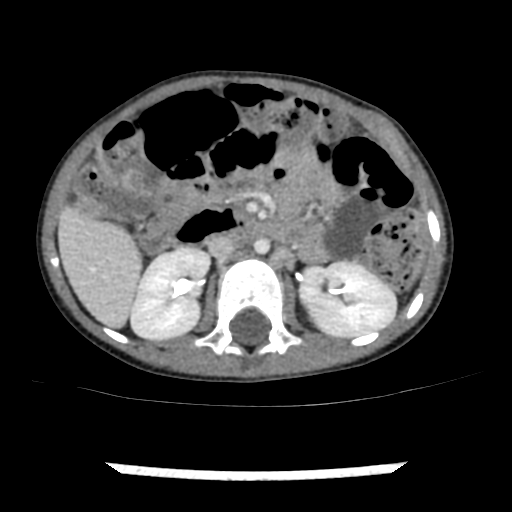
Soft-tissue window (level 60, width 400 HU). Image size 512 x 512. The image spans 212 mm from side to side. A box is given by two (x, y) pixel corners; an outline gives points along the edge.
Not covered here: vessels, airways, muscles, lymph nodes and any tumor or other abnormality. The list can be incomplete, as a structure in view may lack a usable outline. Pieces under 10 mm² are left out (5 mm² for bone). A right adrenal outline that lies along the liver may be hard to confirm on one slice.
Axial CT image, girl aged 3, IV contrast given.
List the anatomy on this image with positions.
Vertebral canal: (230, 306)-(270, 344)
Liver: outline (64, 206) (118, 226) (131, 236) (139, 250) (140, 267) (131, 305) (118, 328) (105, 325) (89, 311) (66, 274) (58, 245) (58, 217)
Duodenum: (173, 206)-(269, 244)
Small bowel: outline (239, 127) (256, 134) (276, 130) (279, 143) (287, 147) (306, 144) (310, 140) (334, 144) (350, 136) (370, 136) (387, 148) (413, 182) (415, 197) (411, 203) (376, 217) (367, 226) (355, 257) (350, 259) (327, 263) (302, 261) (292, 248) (271, 240) (269, 218) (277, 202) (272, 192) (260, 192) (237, 206) (225, 203) (192, 209) (171, 229) (170, 245) (151, 257) (147, 255) (140, 246) (139, 237) (158, 212) (156, 193) (161, 177) (177, 164) (204, 153)
Large bowel: outline (225, 80) (266, 84) (319, 100) (345, 112) (350, 126) (333, 142) (310, 137) (301, 143) (287, 145) (280, 141) (278, 129) (272, 128) (263, 133) (254, 131) (243, 123) (238, 113) (238, 123) (229, 134) (159, 173) (154, 193) (155, 212) (150, 217) (133, 225) (123, 225) (86, 213) (70, 203) (67, 196) (70, 184) (112, 124) (131, 115) (137, 118) (148, 106) (182, 90) (200, 87) (219, 93) (216, 84); outline (407, 207) (417, 208) (423, 217) (427, 229) (427, 249) (420, 279) (410, 290) (401, 293) (381, 275) (361, 262) (358, 255) (372, 223)
Right kidney: outline (177, 246) (197, 248) (209, 256) (207, 271) (199, 281) (202, 288) (198, 298) (199, 319) (189, 331) (178, 337) (162, 340) (140, 337) (132, 331) (129, 319) (142, 276) (158, 255)
Left kidney: outline (342, 261) (364, 266) (394, 292) (396, 311) (387, 326) (354, 337) (341, 337) (322, 331) (312, 322) (299, 297) (304, 269) (309, 265) (327, 266)
Bone: (104, 328)-(127, 342); outline (250, 259) (269, 267) (279, 282) (283, 326) (300, 342) (289, 345) (283, 353) (276, 350) (261, 353) (260, 350) (270, 343) (272, 325) (260, 308) (250, 304) (237, 311) (228, 324) (231, 335) (228, 345) (238, 348) (240, 353) (224, 350) (217, 353) (209, 345) (196, 345) (196, 340) (206, 337) (217, 325) (221, 287) (231, 267); (352, 332)-(378, 345); (407, 293)-(423, 317); (427, 211)-(439, 241)
Body surface (skin): outline (220, 71) (287, 74) (353, 95) (395, 120) (429, 164) (443, 192) (451, 219) (451, 270) (431, 317) (411, 339) (394, 351) (353, 368) (292, 379) (256, 383) (184, 380) (144, 371) (107, 353) (83, 336) (55, 304) (40, 270) (36, 230) (46, 186) (63, 155) (87, 130) (143, 92) (181, 76)